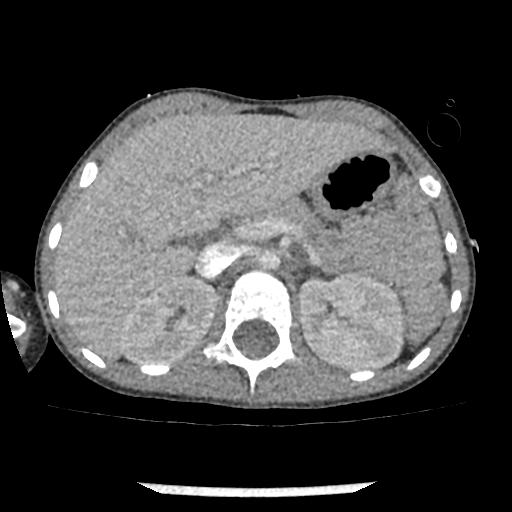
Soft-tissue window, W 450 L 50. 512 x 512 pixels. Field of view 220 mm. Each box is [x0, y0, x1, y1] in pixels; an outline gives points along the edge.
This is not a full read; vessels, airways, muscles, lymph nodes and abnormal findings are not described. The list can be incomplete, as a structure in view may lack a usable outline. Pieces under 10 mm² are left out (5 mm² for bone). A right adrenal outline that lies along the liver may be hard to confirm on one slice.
Axial CT image, boy aged 6, with intravenous contrast.
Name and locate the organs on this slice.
| Structure | Location |
|---|---|
| Spinal canal | outline 248,321 265,322 272,327 275,333 276,339 273,348 267,354 261,357 247,357 239,352 234,345 234,332 241,324 |
| Liver | outline 232,114 354,124 375,132 393,150 353,151 331,163 294,195 258,211 221,217 218,226 208,231 172,237 168,241 170,244 187,247 194,252 190,269 151,289 130,309 118,332 118,359 98,354 75,335 59,301 55,264 60,237 68,218 108,158 139,128 175,116; about 65.6 cm² on this slice |
| Stomach | outline 360,152 377,152 393,161 395,174 390,188 379,200 356,213 336,221 323,218 312,202 312,190 316,182 338,161; about 7.6 cm² on this slice |
| Pancreas | outline 290,198 297,198 302,201 320,221 321,228 319,233 315,237 312,237 302,227 292,221 283,218 269,218 264,215 264,212 268,208; about 2.1 cm² on this slice |
| Small intestine | outline 382,209 412,218 419,227 424,246 441,252 446,269 431,290 425,310 407,311 393,282 349,271 328,274 320,267 315,245 324,230 333,228 338,231 343,221 362,214 373,216; about 14.3 cm² on this slice |
| Large intestine | outline 404,172 410,174 415,179 429,204 439,230 440,245 438,247 433,248 425,245 422,230 417,220 411,215 398,211 393,204 393,185 398,176; outline 439,286 443,286 447,292 447,303 441,320 434,331 424,341 419,345 412,346 406,339 404,318 409,314 422,313 427,311 430,306 432,292; about 5.9 cm² on this slice |
| Right kidney | outline 183,277 197,278 215,292 215,310 207,331 190,351 175,361 143,364 130,360 120,346 120,332 127,317 152,291; about 11.3 cm² on this slice |
| Left kidney | outline 347,273 385,284 399,301 401,347 397,356 385,365 374,368 334,365 316,354 304,339 299,311 300,287 307,280 328,282; about 15.3 cm² on this slice |
| Skeleton | [8, 315, 25, 336]; [48, 223, 62, 248]; [48, 291, 59, 317]; [79, 162, 97, 187]; [82, 348, 105, 367]; [141, 364, 169, 375]; outline 254,271 269,274 286,289 291,315 289,341 294,358 260,371 252,390 245,368 224,359 219,361 214,356 208,357 204,349 216,345 221,339 226,325 225,313 237,280 with a hole 259,315 276,329 280,342 264,358 250,360 235,347 231,337 244,319; [350, 370, 373, 381]; [407, 348, 429, 369]; [419, 175, 440, 197]; [445, 232, 456, 252]; [450, 290, 461, 311] |
| Outer skin contour | outline 175,88 207,88 260,99 325,94 348,96 383,108 417,135 457,201 475,255 475,286 469,314 453,348 430,375 394,395 351,405 325,409 238,409 119,393 93,381 57,353 29,357 21,351 1,309 4,305 1,278 19,276 31,267 40,230 54,197 78,159 100,133 130,105 157,92 |